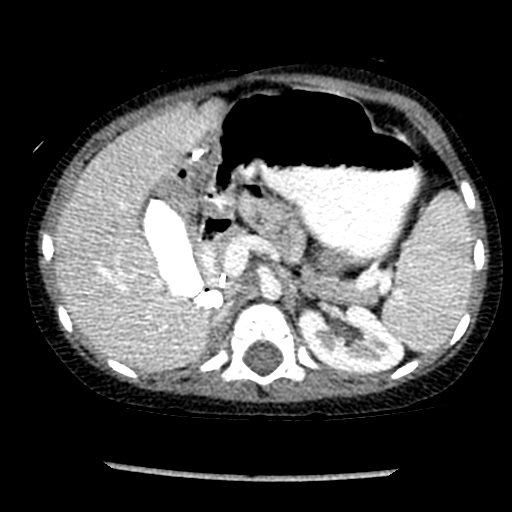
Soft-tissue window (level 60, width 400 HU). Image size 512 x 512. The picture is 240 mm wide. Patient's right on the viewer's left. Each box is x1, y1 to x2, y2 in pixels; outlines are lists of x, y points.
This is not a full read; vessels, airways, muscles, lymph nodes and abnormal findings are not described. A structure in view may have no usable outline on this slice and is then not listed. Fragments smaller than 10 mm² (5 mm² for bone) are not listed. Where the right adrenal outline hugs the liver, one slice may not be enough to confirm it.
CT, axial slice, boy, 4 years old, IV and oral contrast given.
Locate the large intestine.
At x1=308 y1=245 x2=360 y2=273.
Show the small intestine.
Outline [216, 125, 211, 140, 211, 159, 201, 181, 201, 207, 195, 235, 195, 262, 199, 275, 208, 286, 219, 288, 223, 295, 220, 307, 208, 308, 164, 281, 144, 230, 143, 213, 154, 186]; outline [245, 177, 258, 180, 296, 211, 306, 234, 305, 246, 296, 263, 292, 265, 285, 263, 276, 245, 242, 219, 238, 207, 237, 188].
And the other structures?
- Liver: outline [210, 100, 222, 103, 220, 118, 155, 183, 140, 211, 141, 228, 160, 280, 166, 288, 194, 303, 205, 318, 205, 346, 195, 359, 177, 367, 164, 370, 134, 367, 92, 345, 70, 315, 57, 272, 56, 248, 61, 219, 85, 168, 119, 136, 170, 108, 200, 105]
- Duodenum: outline [203, 214, 209, 216, 230, 216, 236, 221, 222, 230, 214, 240, 218, 268, 218, 280, 213, 285, 210, 285, 205, 280, 198, 262, 198, 228, 200, 217]
- Stomach: outline [298, 86, 330, 89, 364, 103, 380, 130, 405, 138, 419, 152, 421, 171, 415, 191, 390, 251, 380, 259, 352, 258, 318, 239, 307, 226, 300, 209, 255, 173, 244, 174, 237, 179, 228, 211, 215, 214, 204, 208, 204, 180, 214, 158, 214, 139, 229, 103, 251, 92]
- Pancreas: x1=217 y1=225 x2=242 y2=264; outline [305, 264, 325, 276, 355, 280, 352, 285, 360, 291, 365, 291, 374, 286, 378, 292, 377, 298, 371, 304, 364, 304, 355, 301, 339, 302, 313, 297, 306, 292, 300, 280, 300, 268]
- Spinal canal: x1=245 y1=343 x2=281 y2=372
- Left kidney: outline [353, 304, 370, 311, 401, 340, 404, 352, 396, 364, 377, 371, 356, 373, 324, 362, 309, 349, 302, 335, 300, 313, 304, 310, 316, 310, 327, 322, 337, 323]
- Spleen: outline [442, 192, 456, 193, 465, 209, 471, 240, 471, 281, 465, 305, 449, 337, 433, 351, 420, 354, 410, 349, 385, 322, 383, 312, 406, 244, 428, 204]
- Bones: x1=42 y1=234 x2=54 y2=260; x1=58 y1=306 x2=71 y2=331; x1=108 y1=359 x2=136 y2=377; x1=200 y1=350 x2=227 y2=371; outline [260, 304, 273, 306, 282, 314, 293, 337, 295, 364, 303, 370, 304, 375, 300, 380, 281, 376, 269, 383, 261, 384, 243, 378, 226, 380, 222, 376, 232, 362, 234, 351, 231, 340, 240, 315, 248, 308] with a hole [257, 339, 268, 339, 283, 354, 281, 364, 265, 377, 253, 372, 242, 361, 244, 351]; x1=298 y1=346 x2=317 y2=367; x1=391 y1=361 x2=418 y2=378; x1=450 y1=314 x2=469 y2=343; x1=461 y1=182 x2=474 y2=208; x1=474 y1=240 x2=484 y2=269
- Skin surface: outline [300, 61, 358, 66, 403, 82, 429, 98, 460, 136, 487, 186, 501, 237, 501, 293, 493, 323, 478, 352, 461, 375, 440, 393, 397, 411, 365, 417, 311, 416, 290, 420, 253, 416, 209, 417, 131, 406, 91, 390, 53, 351, 34, 318, 28, 298, 24, 268, 26, 229, 46, 179, 75, 139, 93, 121, 148, 88, 195, 72, 255, 70]